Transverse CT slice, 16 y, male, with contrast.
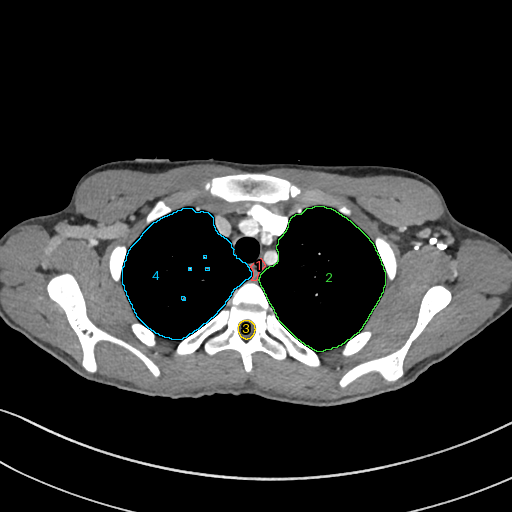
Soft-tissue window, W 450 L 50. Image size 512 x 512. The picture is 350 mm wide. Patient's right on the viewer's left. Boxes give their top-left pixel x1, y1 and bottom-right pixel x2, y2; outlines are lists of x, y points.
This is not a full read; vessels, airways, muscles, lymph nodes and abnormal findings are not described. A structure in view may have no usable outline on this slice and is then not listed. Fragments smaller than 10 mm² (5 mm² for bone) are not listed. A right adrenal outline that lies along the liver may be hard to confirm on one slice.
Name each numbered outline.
1: esophagus
2: left lung
3: vertebral canal
4: right lung
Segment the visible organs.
[{"structure": "vertebral canal", "location": ["x1=238 y1=320 x2=255 y2=339"]},
{"structure": "right lung", "location": ["outline [182, 208, 208, 212, 213, 217, 217, 232, 231, 243, 233, 253, 247, 264, 251, 276, 233, 290, 225, 304, 206, 323, 182, 339, 171, 339, 155, 333, 136, 316, 122, 284, 122, 267, 130, 247, 153, 222]"]},
{"structure": "left lung", "location": ["outline [314, 206, 331, 208, 358, 227, 373, 243, 385, 271, 383, 292, 359, 332, 341, 345, 323, 351, 305, 345, 278, 320, 258, 280, 266, 268, 277, 262, 276, 245, 290, 218]"]},
{"structure": "esophagus", "location": ["x1=250 y1=258 x2=265 y2=280"]},
{"structure": "bone", "location": ["outline [64, 274, 71, 275, 76, 281, 84, 300, 87, 318, 98, 329, 143, 354, 157, 367, 158, 375, 154, 375, 132, 351, 118, 343, 105, 339, 98, 340, 93, 347, 96, 364, 95, 370, 89, 371, 85, 368, 82, 363, 83, 350, 79, 338, 70, 325, 63, 308, 50, 297, 47, 290, 47, 286, 52, 279]", "x1=110 y1=247 x2=125 y2=280", "outline [134, 324, 140, 324, 153, 334, 153, 345, 147, 345, 134, 333, 132, 329, 132, 326]", "outline [159, 202, 162, 202, 168, 207, 170, 209, 169, 211, 148, 221, 147, 218, 149, 214]", "outline [248, 283, 255, 284, 263, 293, 268, 306, 265, 310, 266, 316, 274, 316, 296, 340, 311, 350, 317, 356, 318, 365, 310, 366, 290, 355, 285, 344, 266, 329, 266, 335, 284, 348, 285, 357, 276, 359, 264, 351, 255, 351, 250, 354, 252, 367, 246, 371, 241, 354, 237, 350, 222, 349, 212, 354, 206, 351, 206, 344, 222, 334, 228, 328, 227, 323, 206, 336, 191, 353, 177, 352, 181, 342, 222, 311, 229, 311, 234, 295] with a hole [246, 318, 255, 324, 256, 332, 247, 343, 244, 343, 238, 335, 237, 325]", "x1=206 y1=174 x2=299 y2=203", "outline [434, 286, 442, 286, 445, 288, 450, 293, 451, 299, 445, 307, 431, 318, 418, 336, 411, 342, 403, 359, 402, 374, 394, 380, 388, 380, 379, 371, 372, 370, 342, 386, 340, 381, 350, 370, 363, 363, 388, 356, 402, 348, 416, 326, 423, 297, 427, 291]", "x1=341 y1=207 x2=349 y2=213", "outline [362, 332, 370, 333, 368, 340, 355, 353, 345, 355, 343, 352, 348, 342]", "outline [378, 238, 387, 243, 393, 252, 396, 264, 395, 275, 393, 278, 390, 278, 388, 275, 376, 246, 376, 240]"]},
{"structure": "body surface (skin)", "location": ["outline [140, 158, 223, 160, 243, 164, 383, 166, 413, 172, 438, 190, 456, 219, 510, 250, 511, 308, 403, 387, 337, 405, 304, 405, 252, 394, 161, 397, 88, 379, 1, 320, 0, 237, 21, 222, 62, 209, 80, 180, 91, 170, 111, 162]"]}]